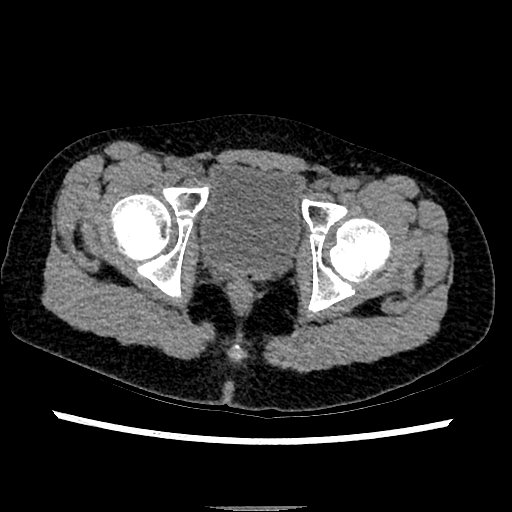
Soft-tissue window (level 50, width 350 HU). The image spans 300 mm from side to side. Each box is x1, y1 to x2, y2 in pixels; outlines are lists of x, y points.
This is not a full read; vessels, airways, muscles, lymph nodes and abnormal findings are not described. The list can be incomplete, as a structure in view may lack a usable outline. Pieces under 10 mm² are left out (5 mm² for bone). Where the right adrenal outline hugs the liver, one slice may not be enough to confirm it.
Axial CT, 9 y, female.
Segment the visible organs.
The urinary bladder is at outline [213, 165, 292, 173, 303, 178, 304, 185, 297, 199, 299, 236, 284, 266, 269, 271, 244, 271, 220, 267, 207, 259, 201, 246, 200, 227, 210, 200, 210, 167]. Rectum: x1=226 y1=280 x2=253 y2=313. Uterus and cervix at x1=220 y1=269 x2=260 y2=280. The right femoral head is at outline [133, 195, 146, 195, 156, 199, 164, 206, 170, 219, 170, 230, 166, 243, 156, 254, 145, 259, 131, 257, 119, 249, 111, 220, 111, 213, 115, 205, 122, 199]. The left femoral head is at outline [355, 219, 370, 220, 380, 226, 387, 236, 390, 252, 389, 258, 381, 268, 357, 281, 343, 276, 335, 268, 330, 257, 330, 251, 336, 242, 338, 230, 345, 223]. The other bones are at outline [170, 187, 206, 187, 208, 189, 206, 202, 192, 219, 191, 229, 182, 256, 180, 293, 177, 296, 167, 294, 137, 270, 139, 266, 161, 255, 168, 254, 177, 243, 179, 230, 176, 213, 163, 192, 165, 188]; outline [305, 199, 336, 204, 346, 210, 345, 214, 327, 230, 321, 248, 321, 262, 342, 281, 349, 284, 354, 293, 317, 311, 308, 308, 313, 287, 313, 264, 310, 243, 312, 232, 302, 213, 302, 202]. The outer skin contour is at outline [229, 114, 262, 114, 295, 120, 410, 164, 451, 185, 474, 213, 491, 257, 495, 302, 491, 323, 484, 336, 464, 354, 405, 387, 352, 405, 303, 412, 248, 411, 178, 401, 137, 389, 23, 342, 10, 324, 1, 297, 1, 257, 22, 202, 47, 163, 71, 143, 97, 132].